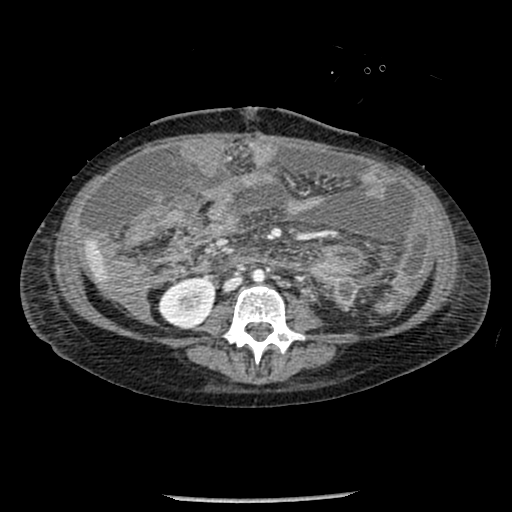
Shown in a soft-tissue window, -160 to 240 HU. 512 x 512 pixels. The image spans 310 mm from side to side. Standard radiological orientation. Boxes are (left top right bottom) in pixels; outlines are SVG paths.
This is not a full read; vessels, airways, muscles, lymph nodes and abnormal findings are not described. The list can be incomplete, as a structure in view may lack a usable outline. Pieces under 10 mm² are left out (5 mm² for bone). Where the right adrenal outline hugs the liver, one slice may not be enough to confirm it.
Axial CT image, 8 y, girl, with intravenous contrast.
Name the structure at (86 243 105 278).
Liver.
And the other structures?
Right kidney: (159 278 215 327); 8.0 cm²
Bones: outline M256 286H263L277 293L283 303L287 328L303 337L302 339H293L283 352L275 344L269 343L263 349L257 363L254 351L247 343L238 346L235 341L230 342L225 337L232 325L239 295L245 289Z with a hole M260 320L269 322L274 330L263 341L258 342L244 331V326L249 321L256 322Z
Skin surface: outline M244 106L290 110L383 142L414 159L439 182L472 226L489 267L487 310L480 326L466 342L419 369L342 397L277 407H216L169 401L111 383L63 358L33 331L20 297L22 263L39 225L78 171L115 141L160 118L193 110Z